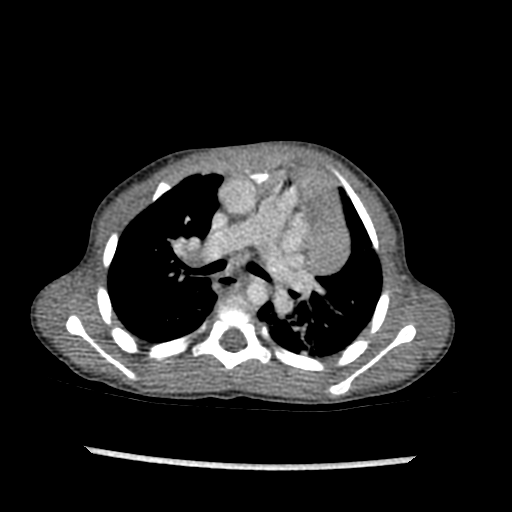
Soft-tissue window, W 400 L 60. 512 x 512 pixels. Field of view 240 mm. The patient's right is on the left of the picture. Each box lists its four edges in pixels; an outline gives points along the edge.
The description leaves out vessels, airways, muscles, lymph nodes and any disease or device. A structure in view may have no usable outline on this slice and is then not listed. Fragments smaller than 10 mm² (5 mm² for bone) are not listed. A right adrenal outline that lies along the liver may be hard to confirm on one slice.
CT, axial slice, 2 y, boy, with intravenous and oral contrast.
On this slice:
Vertebral canal: left=220, top=328, right=245, bottom=349. Right lung: outline (211, 174) (219, 176) (221, 181) (215, 190) (217, 206) (207, 232) (201, 237) (181, 232) (165, 240) (174, 254) (169, 260) (172, 269) (167, 277) (174, 277) (178, 284) (187, 278) (205, 278) (215, 298) (203, 320) (191, 331) (163, 341) (146, 339) (124, 324) (112, 304) (108, 275) (118, 243) (131, 222) (156, 201) (161, 202) (167, 192) (191, 176). The left lung is at left=274, top=320, right=296, bottom=346; left=299, top=304, right=309, bottom=320; outline (346, 201) (350, 202) (369, 239) (369, 244) (361, 250) (370, 250) (375, 255) (381, 285) (369, 318) (354, 337) (341, 348) (320, 354) (316, 347) (316, 338) (310, 334) (311, 326) (316, 323) (312, 300) (322, 300) (324, 308) (335, 316) (348, 317) (330, 300) (328, 295) (331, 291) (321, 282) (323, 278) (331, 278) (339, 273) (352, 254) (352, 228) (346, 218). The esophagus is at left=213, top=272, right=243, bottom=291. The bone is at outline (73, 315) (80, 321) (84, 331) (92, 341) (106, 354) (130, 371) (134, 375) (132, 378) (129, 377) (113, 363) (108, 361) (86, 339) (80, 335) (71, 333) (67, 329) (66, 323) (70, 316); left=97, top=289, right=110, bottom=323; left=103, top=235, right=117, bottom=265; left=113, top=328, right=135, bottom=352; left=151, top=339, right=185, bottom=359; left=153, top=182, right=169, bottom=199; outline (230, 309) (240, 311) (247, 316) (247, 322) (253, 326) (258, 343) (270, 354) (266, 362) (264, 363) (257, 358) (250, 358) (236, 364) (232, 368) (227, 368) (211, 353) (199, 353) (194, 355) (193, 349) (209, 337) (214, 324) (220, 319) (220, 313) (223, 310) with a hole (231, 325) (238, 327) (243, 332) (248, 343) (245, 349) (235, 353) (222, 349) (217, 341) (222, 333); left=251, top=173, right=268, bottom=183; outline (276, 352) (281, 354) (289, 352) (297, 355) (304, 355) (315, 360) (320, 365) (321, 368) (318, 370) (305, 370) (294, 367) (277, 357); outline (407, 325) (411, 325) (415, 329) (413, 337) (408, 342) (403, 342) (390, 348) (370, 366) (356, 375) (350, 382) (349, 387) (346, 391) (337, 394) (332, 393) (330, 391) (330, 388) (332, 386) (337, 385) (346, 380) (384, 350) (396, 338) (400, 331); outline (340, 177) (348, 184) (365, 208) (375, 230) (378, 242) (377, 246) (374, 245); left=340, top=341, right=366, bottom=364; left=372, top=295, right=388, bottom=332. Body surface (skin) at outline (272, 140) (303, 141) (329, 148) (362, 170) (386, 196) (399, 219) (411, 270) (446, 302) (452, 314) (451, 341) (430, 370) (393, 393) (329, 405) (291, 405) (245, 399) (164, 399) (121, 391) (86, 379) (46, 348) (32, 324) (34, 301) (44, 287) (79, 260) (96, 210) (117, 185) (151, 162) (175, 152).